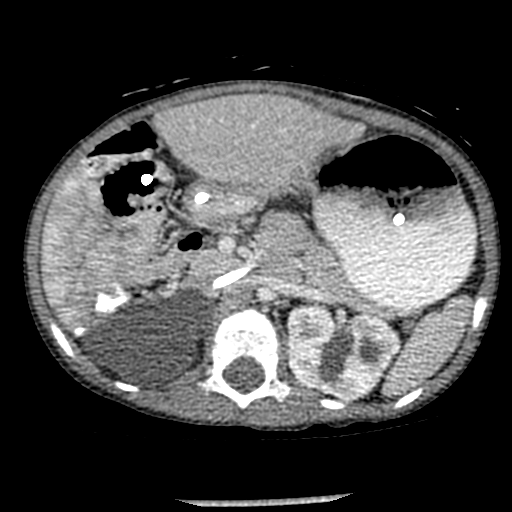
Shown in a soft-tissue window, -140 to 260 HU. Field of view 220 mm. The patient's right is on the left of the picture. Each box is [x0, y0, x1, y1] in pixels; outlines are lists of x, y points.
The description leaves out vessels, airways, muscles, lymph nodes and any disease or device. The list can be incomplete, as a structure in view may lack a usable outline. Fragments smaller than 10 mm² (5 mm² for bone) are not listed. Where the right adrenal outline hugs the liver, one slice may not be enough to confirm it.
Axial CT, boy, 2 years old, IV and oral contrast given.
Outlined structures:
[{"structure": "small intestine", "location": ["outline 143,156 165,161 172,171 171,184 164,199 167,216 161,231 161,253 196,226 215,236 217,242 199,250 187,272 174,273 139,290 126,309 90,323 72,324 66,331 48,305 39,273 41,235 50,199 74,165 85,177 96,180 122,162"]},
{"structure": "large intestine", "location": ["[71, 326, 85, 337]", "outline 144,117 151,122 161,138 163,148 160,151 125,159 95,178 88,177 79,169 78,161 96,143 122,126"]},
{"structure": "right kidney", "location": ["outline 184,288 195,288 213,297 216,307 197,357 179,376 156,385 132,383 94,362 83,351 80,337 93,323 145,310"]},
{"structure": "liver", "location": ["outline 236,93 287,96 342,120 363,123 365,128 356,139 325,147 293,183 265,195 253,195 220,179 207,177 186,164 166,143 153,119 165,108"]},
{"structure": "stomach", "location": ["[184, 179, 262, 222]", "outline 390,132 418,138 446,158 465,190 477,232 475,259 466,279 439,301 411,312 383,307 351,286 334,251 313,225 306,202 306,178 325,149 347,146"]},
{"structure": "pancreas", "location": ["[191, 248, 229, 275]", "outline 267,212 288,213 300,219 333,255 349,286 360,297 375,305 365,305 315,286 307,282 303,276 300,283 294,283 260,271 268,250 260,237 259,225 262,216"]},
{"structure": "duodenum", "location": ["outline 252,261 255,261 257,263 256,266 252,271 240,280 220,288 212,287 211,283 216,276 239,268 244,264"]},
{"structure": "spinal canal", "location": ["[222, 358, 266, 393]"]},
{"structure": "left kidney", "location": ["outline 301,304 321,306 336,324 346,329 353,316 371,314 387,322 397,333 401,343 399,350 376,385 356,401 340,399 308,387 292,374 288,363 287,324 294,307"]},
{"structure": "spleen", "location": ["outline 461,294 471,297 471,316 461,340 446,362 415,388 394,397 383,396 382,382 418,320 434,313 444,302"]},
{"structure": "skeleton", "location": ["outline 52,324 55,325 63,334 72,351 72,355 69,355 58,342 52,330", "[116, 382, 137, 391]", "outline 250,309 262,314 274,330 278,344 275,378 284,383 289,392 280,401 274,395 266,395 255,398 245,407 241,407 227,395 210,388 206,389 202,384 212,375 209,372 214,364 212,350 216,344 214,339 220,324 224,319 with a hole 242,354 252,355 265,370 265,381 257,389 245,395 232,389 221,377 221,371 225,366", "[321, 399, 343, 409]", "[395, 388, 421, 407]", "[473, 298, 486, 327]"]},
{"structure": "outer skin contour", "location": ["outline 247,77 308,83 391,104 447,135 467,154 482,175 494,203 500,239 499,282 493,310 480,344 466,368 444,392 421,409 384,422 299,431 260,431 179,423 141,413 91,391 58,363 44,343 26,296 23,245 34,200 57,162 79,141 141,100 192,84"]}]